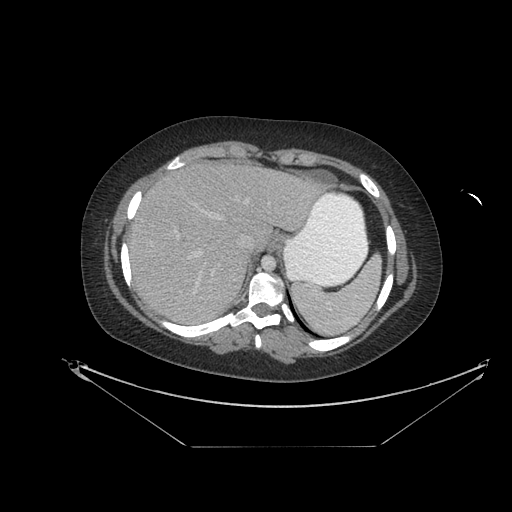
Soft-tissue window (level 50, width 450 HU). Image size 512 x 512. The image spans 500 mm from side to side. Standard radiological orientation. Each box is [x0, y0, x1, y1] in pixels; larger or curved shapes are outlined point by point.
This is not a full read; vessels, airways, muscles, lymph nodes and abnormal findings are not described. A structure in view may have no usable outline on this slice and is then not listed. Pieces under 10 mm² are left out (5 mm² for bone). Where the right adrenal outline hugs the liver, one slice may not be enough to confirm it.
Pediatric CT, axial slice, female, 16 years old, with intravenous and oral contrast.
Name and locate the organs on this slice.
Spinal canal: [254, 303, 271, 316]
Esophagus: [266, 233, 285, 253]
Liver: outline 194,163 274,169 320,184 324,191 310,204 298,230 279,226 273,229 264,245 247,260 237,293 218,315 198,324 181,324 157,313 139,295 132,277 128,245 136,212 149,189 168,173
Spleen: outline 376,253 381,259 379,285 373,302 363,317 349,329 334,335 324,335 313,329 294,302 291,293 292,284 302,282 328,292 337,292 352,282
Stomach: outline 333,190 353,197 361,207 367,255 354,274 336,286 290,280 284,264 284,245 304,228 313,203 321,195
Bones: [121, 244, 131, 284]; outline 137,192 141,194 141,199 133,217 129,218 127,216 127,208 130,200; outline 260,272 268,274 275,280 270,283 274,291 277,294 281,294 282,299 272,306 261,301 254,304 250,309 261,318 273,314 279,315 280,319 277,324 257,328 250,321 244,321 234,326 228,322 215,331 193,337 186,337 175,333 164,325 165,322 186,326 199,325 222,318 228,314 235,315 248,305 250,282 253,277; outline 176,158 178,158 178,161 183,164 176,168 169,169 168,166; [255, 335, 261, 347]; [282, 304, 293, 321]; [309, 337, 348, 351]; outline 362,174 366,176 375,185 379,192 379,195 373,195 364,187 360,177; outline 389,275 391,275 392,277 392,284 385,301 379,308 377,306 377,300 383,285; [386, 226, 396, 253]
Skin surface: outline 203,116 307,120 340,126 373,141 405,169 433,216 442,264 435,303 425,320 406,339 357,369 312,381 275,383 226,377 175,365 115,339 98,324 86,300 80,265 82,220 92,192 106,171 136,144 172,124